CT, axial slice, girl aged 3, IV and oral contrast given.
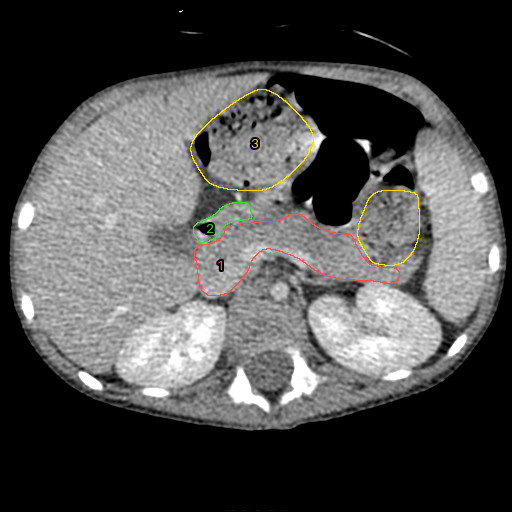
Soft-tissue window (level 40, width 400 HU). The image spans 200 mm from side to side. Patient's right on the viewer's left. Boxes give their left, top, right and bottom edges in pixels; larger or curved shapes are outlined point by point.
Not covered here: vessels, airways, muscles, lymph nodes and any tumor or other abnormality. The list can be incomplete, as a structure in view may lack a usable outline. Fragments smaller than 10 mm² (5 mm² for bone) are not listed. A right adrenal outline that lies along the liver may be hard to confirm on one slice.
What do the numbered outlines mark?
1: pancreas
2: duodenum
3: large intestine
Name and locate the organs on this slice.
| Label | Position |
|---|---|
| Spinal canal | left=248, top=354, right=289, bottom=389 |
| Liver | outline (251, 74) (268, 76) (231, 99) (185, 138) (188, 158) (198, 177) (191, 218) (185, 223) (156, 220) (146, 231) (152, 248) (192, 263) (195, 276) (193, 294) (180, 303) (138, 320) (121, 338) (113, 362) (105, 372) (97, 374) (82, 367) (66, 356) (48, 333) (34, 310) (24, 280) (24, 243) (34, 205) (49, 174) (70, 143) (89, 124) (130, 100) (190, 82); about 54.6 cm² on this slice |
| Gallbladder | left=149, top=223, right=193, bottom=256; about 1.8 cm² on this slice |
| Spleen | outline (427, 132) (445, 139) (458, 153) (475, 188) (484, 217) (486, 258) (483, 283) (473, 310) (462, 323) (454, 323) (438, 313) (424, 291) (432, 256) (433, 229) (418, 175) (416, 150) (420, 138); about 14.2 cm² on this slice |
| Stomach | left=253, top=190, right=291, bottom=219; about 1.4 cm² on this slice |
| Pancreas | outline (292, 213) (301, 214) (324, 230) (350, 234) (370, 264) (394, 267) (399, 271) (399, 277) (392, 283) (339, 279) (314, 270) (292, 255) (267, 248) (252, 259) (247, 272) (229, 292) (207, 295) (201, 290) (194, 258) (194, 249) (198, 245) (217, 240) (228, 226) (274, 221); about 12.5 cm² on this slice |
| Duodenum | outline (232, 202) (246, 202) (250, 207) (252, 216) (251, 218) (232, 221) (226, 224) (215, 238) (209, 241) (199, 242) (193, 233) (193, 226) (197, 222) (214, 214) (222, 206); about 1.9 cm² on this slice |
| Small intestine | outline (279, 71) (366, 82) (397, 92) (415, 104) (426, 120) (409, 157) (413, 169) (412, 185) (373, 186) (361, 202) (355, 223) (346, 229) (330, 229) (317, 223) (293, 200) (289, 186) (292, 178) (316, 151) (319, 136) (313, 122) (272, 79); about 22.5 cm² on this slice |
| Large intestine | outline (257, 89) (277, 94) (302, 117) (312, 132) (312, 146) (304, 160) (272, 187) (237, 190) (213, 185) (204, 178) (192, 158) (192, 140) (222, 110); outline (381, 190) (410, 191) (418, 197) (417, 242) (411, 254) (403, 262) (394, 265) (372, 262) (357, 236) (358, 223) (368, 198); about 19.7 cm² on this slice |
| Right kidney | outline (189, 302) (206, 302) (225, 311) (223, 342) (210, 369) (192, 383) (178, 387) (139, 385) (122, 378) (117, 372) (117, 358) (131, 330) (152, 316) (174, 312); about 10.8 cm² on this slice |
| Left kidney | outline (366, 285) (395, 288) (413, 296) (430, 310) (440, 326) (441, 340) (429, 358) (407, 369) (375, 373) (348, 368) (323, 350) (307, 320) (309, 305) (323, 296) (349, 299); about 13.7 cm² on this slice |
| Skeleton | left=18, top=203, right=33, bottom=228; left=21, top=295, right=34, bottom=319; left=79, top=372, right=101, bottom=389; left=143, top=388, right=167, bottom=396; outline (240, 369) (250, 385) (251, 392) (255, 396) (260, 396) (267, 403) (270, 409) (268, 412) (256, 403) (246, 403) (243, 401) (236, 402) (228, 392); outline (289, 350) (297, 350) (298, 355) (303, 359) (310, 371) (314, 374) (322, 376) (324, 378) (324, 381) (321, 382) (319, 380) (308, 394) (300, 394) (297, 397) (294, 397) (283, 403) (283, 397) (294, 389) (291, 384) (292, 375) (294, 372) (294, 355); left=386, top=370, right=409, bottom=380; left=449, top=335, right=466, bottom=355; left=471, top=173, right=487, bottom=192; left=488, top=246, right=499, bottom=271 |
| Outer skin contour | outline (240, 60) (347, 64) (402, 72) (434, 93) (477, 145) (495, 183) (507, 227) (507, 280) (493, 318) (475, 348) (436, 385) (390, 403) (287, 429) (228, 429) (156, 417) (93, 399) (63, 381) (31, 345) (12, 299) (8, 250) (16, 202) (48, 139) (79, 104) (117, 82) (146, 74) |